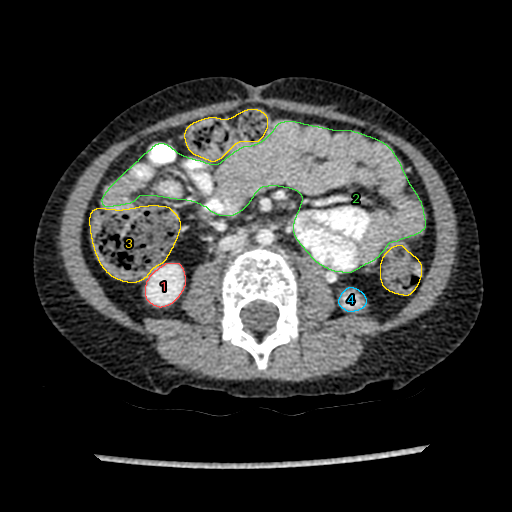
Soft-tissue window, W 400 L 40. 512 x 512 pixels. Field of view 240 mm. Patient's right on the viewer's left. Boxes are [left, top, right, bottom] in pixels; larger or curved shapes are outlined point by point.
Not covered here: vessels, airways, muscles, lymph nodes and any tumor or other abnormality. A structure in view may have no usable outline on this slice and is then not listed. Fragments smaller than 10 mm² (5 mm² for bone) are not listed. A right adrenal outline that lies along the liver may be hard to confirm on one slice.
Pediatric CT, axial slice, girl, 5 years old, IV and oral contrast given.
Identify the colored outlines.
1: right kidney
2: small intestine
3: large intestine
4: left kidney
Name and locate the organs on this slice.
Large intestine: outline 148,205 169,207 177,215 180,221 177,238 166,259 146,277 136,282 122,281 106,272 98,260 90,233 90,213 96,208 121,210; outline 247,109 260,110 267,117 267,128 258,141 240,141 215,161 195,155 188,149 184,133 190,124 208,117 227,119; [380, 245, 421, 295]
Small intestine: outline 284,121 351,130 386,144 421,201 424,229 390,242 378,257 359,268 342,272 316,262 296,239 293,223 302,197 288,187 261,187 249,203 233,215 216,214 194,201 156,195 140,195 134,201 120,205 102,204 101,199 108,188 155,144 164,143 189,158 217,164 239,148 260,142
Right kidney: [145, 263, 185, 307]
Left kidney: [338, 287, 366, 311]
Bones: outline 259,249 283,259 293,275 296,288 297,336 274,347 268,354 264,369 258,367 250,352 223,338 222,324 225,315 222,288 226,273 239,256 with a hole 256,298 271,301 279,309 277,329 260,345 241,329 239,317 240,308
Skin surface: outline 205,77 228,77 251,83 306,77 342,84 375,98 400,114 439,150 457,175 471,205 478,233 482,275 482,298 477,317 466,337 448,356 412,382 396,389 368,388 345,395 285,398 244,398 198,388 153,393 109,374 83,356 59,332 40,301 33,272 36,232 54,187 83,148 120,113 164,88